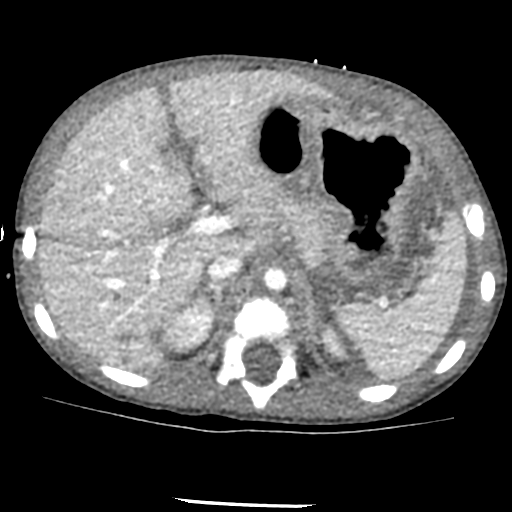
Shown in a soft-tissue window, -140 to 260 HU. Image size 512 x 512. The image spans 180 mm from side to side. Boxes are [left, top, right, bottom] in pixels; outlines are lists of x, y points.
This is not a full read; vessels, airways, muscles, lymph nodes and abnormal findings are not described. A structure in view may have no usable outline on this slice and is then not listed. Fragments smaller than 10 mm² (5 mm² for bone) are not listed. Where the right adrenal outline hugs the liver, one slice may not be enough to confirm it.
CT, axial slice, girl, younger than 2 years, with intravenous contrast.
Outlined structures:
| Structure | Location |
|---|---|
| Spinal canal | [247, 346, 276, 378] |
| Liver | outline 268,69 288,72 336,95 326,101 274,101 263,109 255,123 253,155 263,170 285,187 276,230 248,258 227,253 206,265 195,294 173,312 161,329 164,359 159,365 147,370 131,370 87,354 68,338 50,312 38,265 42,207 66,145 101,108 138,90 212,72 |
| Spleen | outline 450,210 454,210 461,219 466,248 465,279 453,321 442,341 418,368 397,379 381,380 369,369 361,350 340,326 334,312 340,306 356,303 372,303 386,311 414,294 422,283 |
| Stomach | outline 275,103 324,108 365,124 388,123 415,145 418,169 415,185 403,211 401,250 396,260 372,279 352,282 336,266 334,249 345,218 320,191 314,135 307,133 303,166 291,177 275,177 256,157 254,142 258,121 264,111 |
| Pancreas | outline 301,203 309,204 318,211 325,225 330,245 329,256 312,267 309,267 302,259 297,249 290,224 282,209 285,206 |
| Large intestine | [423, 171, 441, 191] |
| Right adrenal gland | [205, 282, 222, 301] |
| Left adrenal gland | [304, 284, 315, 332] |
| Right kidney | outline 198,298 206,298 213,304 215,317 210,334 199,346 187,353 174,354 168,352 163,344 163,333 167,323 185,304 |
| Left kidney | [319, 324, 347, 362] |
| Bones | [21, 226, 36, 259]; [34, 303, 57, 338]; [101, 365, 148, 387]; outline 256,298 267,298 275,303 284,311 289,326 283,335 276,336 271,340 263,335 249,339 241,352 245,374 242,377 229,379 224,385 217,378 224,364 225,343 231,336 236,334 234,320 244,304; outline 285,347 291,348 290,355 295,363 295,377 289,379 286,383 280,386 269,397 265,405 263,407 258,408 254,405 251,397 243,386 242,381 246,380 259,387 264,387 272,383 276,379 277,372 282,364 282,359 284,357 285,351 283,348; [359, 384, 396, 402]; [435, 340, 465, 373]; [463, 204, 484, 238]; [480, 271, 494, 301] |
| Skin surface | outline 214,53 307,60 393,82 433,108 465,149 510,251 507,257 510,292 473,361 452,384 432,399 390,419 339,426 280,425 177,415 129,405 89,388 59,366 30,331 14,286 11,241 20,187 43,136 72,102 113,76 154,62 |